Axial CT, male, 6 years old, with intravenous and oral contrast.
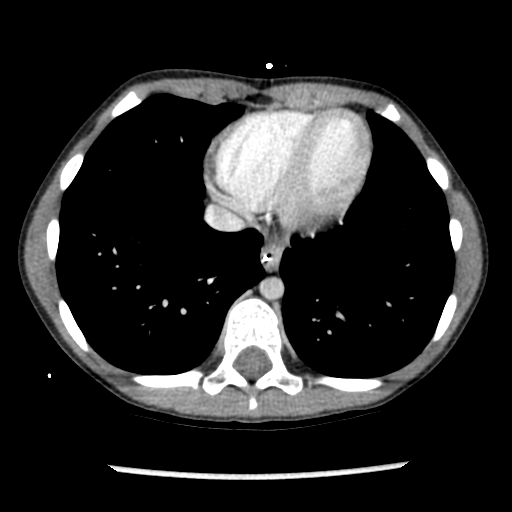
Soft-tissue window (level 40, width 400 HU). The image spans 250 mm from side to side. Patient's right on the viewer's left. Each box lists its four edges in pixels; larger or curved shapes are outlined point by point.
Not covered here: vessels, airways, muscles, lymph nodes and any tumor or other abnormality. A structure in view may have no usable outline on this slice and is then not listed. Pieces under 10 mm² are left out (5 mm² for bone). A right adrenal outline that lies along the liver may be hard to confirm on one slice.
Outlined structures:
The vertebral canal is at left=235, top=348, right=269, bottom=381. Right lung: outline (159, 94) (208, 106) (236, 104) (242, 108) (239, 115) (229, 119) (208, 137) (209, 142) (201, 157) (201, 183) (204, 188) (201, 219) (217, 232) (234, 234) (254, 230) (261, 237) (258, 257) (263, 276) (230, 303) (213, 346) (196, 365) (178, 373) (139, 373) (111, 363) (90, 344) (60, 290) (56, 257) (64, 194) (80, 171) (88, 151) (114, 120) with a hole (210, 275) (217, 277) (209, 286) (203, 280) (195, 280); area 91.9 cm². Left lung: outline (370, 112) (389, 121) (407, 137) (439, 187) (447, 209) (453, 277) (431, 336) (410, 361) (380, 375) (340, 377) (315, 369) (294, 348) (284, 325) (282, 304) (286, 285) (280, 274) (280, 265) (284, 252) (292, 247) (294, 239) (315, 240) (348, 222) (348, 212) (364, 189) (374, 154) (374, 137) (368, 120) with a hole (336, 305) (348, 319) (346, 324) (333, 315); area 67.2 cm². Heart at outline (323, 109) (340, 109) (359, 115) (369, 127) (372, 140) (361, 185) (337, 215) (311, 229) (287, 231) (250, 221) (224, 209) (210, 197) (204, 182) (204, 157) (211, 141) (226, 126) (257, 112); area 39.5 cm². Esophagus at left=260, top=244, right=282, bottom=272; area 1.2 cm². Bone: left=46, top=220, right=58, bottom=258; outline (60, 302) (64, 302) (69, 309) (76, 325) (83, 335) (87, 347) (86, 349) (81, 348) (66, 329) (59, 311); outline (76, 155) (80, 155) (82, 157) (81, 164) (68, 185) (62, 188) (60, 185) (60, 176) (62, 170) (65, 165); left=112, top=91, right=140, bottom=115; left=136, top=372, right=200, bottom=388; outline (249, 299) (257, 299) (266, 304) (278, 320) (276, 327) (280, 338) (281, 360) (288, 373) (301, 379) (301, 389) (294, 394) (276, 385) (264, 388) (257, 385) (258, 380) (273, 367) (273, 364) (267, 352) (255, 344) (241, 349) (232, 362) (232, 367) (245, 380) (245, 385) (228, 383) (214, 394) (208, 393) (203, 388) (205, 378) (218, 368) (226, 353) (224, 339) (229, 313) (237, 304); left=324, top=378, right=379, bottom=391; left=382, top=104, right=399, bottom=120; left=428, top=158, right=448, bottom=188; outline (450, 296) (453, 296) (456, 300) (456, 306) (453, 315) (444, 332) (438, 339) (435, 339) (434, 338) (438, 327) (438, 323) (444, 310) (444, 307) (446, 305) (446, 302); left=450, top=219, right=462, bottom=249. The body surface (skin) is at outline (164, 69) (207, 70) (252, 77) (302, 75) (350, 78) (388, 90) (413, 111) (475, 201) (488, 251) (485, 283) (477, 304) (457, 340) (428, 373) (390, 401) (370, 409) (302, 421) (222, 423) (179, 418) (131, 405) (90, 376) (59, 346) (32, 305) (20, 276) (18, 243) (24, 218) (61, 151) (102, 102) (130, 78).